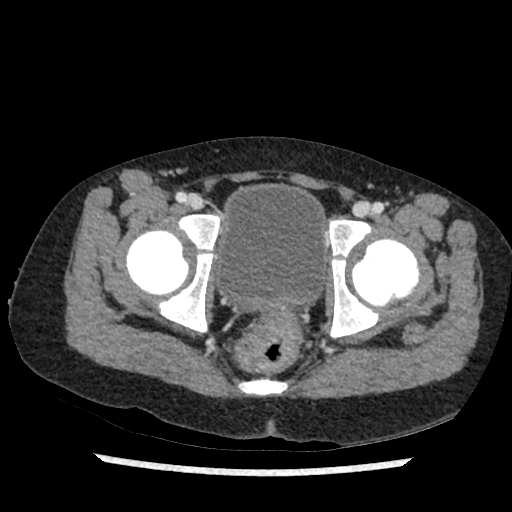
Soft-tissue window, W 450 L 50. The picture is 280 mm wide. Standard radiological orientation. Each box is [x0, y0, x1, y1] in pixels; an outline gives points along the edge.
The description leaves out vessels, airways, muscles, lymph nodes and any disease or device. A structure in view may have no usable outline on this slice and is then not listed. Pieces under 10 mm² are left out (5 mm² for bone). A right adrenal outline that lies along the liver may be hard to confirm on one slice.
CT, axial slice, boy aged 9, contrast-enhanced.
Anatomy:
- Right femoral head: outline 158,229 169,232 177,238 183,249 182,256 188,265 188,272 183,282 176,289 164,294 152,294 141,289 130,276 127,267 127,253 131,243 140,235
- Urinary bladder: outline 264,183 306,190 317,199 325,213 323,288 319,296 308,303 244,305 227,298 218,288 216,261 226,199 240,188
- Rectum: outline 273,309 288,310 296,317 303,340 299,354 289,366 281,371 274,373 248,371 235,359 236,342 252,328 265,312
- Left femoral head: outline 379,239 393,240 407,247 417,262 418,278 414,289 404,297 382,305 375,305 365,300 356,290 352,280 352,269 362,258 367,247
- Other bones: outline 204,253 213,255 205,291 204,313 206,330 198,331 164,316 160,312 159,304 177,295 193,281 196,274 197,256; [179, 214, 220, 250]; [239, 380, 286, 394]; [329, 220, 370, 256]; outline 334,259 345,261 344,279 349,292 360,303 378,315 377,321 372,326 355,333 338,337 333,337 330,334 334,313 334,280 332,272 332,260
- Outer skin contour: outline 244,136 277,136 328,144 410,172 478,208 510,240 510,298 497,338 476,384 449,419 409,435 353,447 298,444 277,439 233,440 177,427 136,409 88,401 42,378 25,362 10,324 10,297 30,246 64,195 86,178 140,156 199,142